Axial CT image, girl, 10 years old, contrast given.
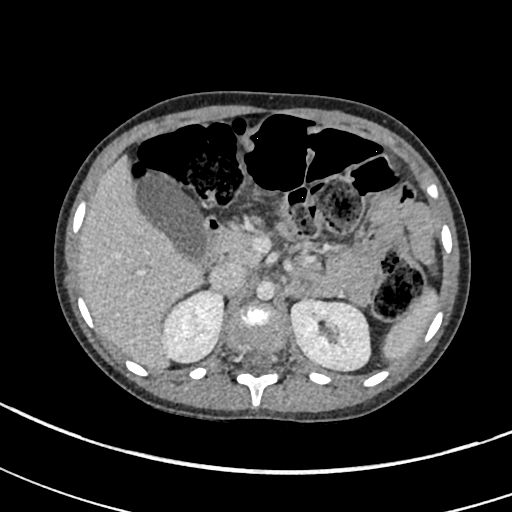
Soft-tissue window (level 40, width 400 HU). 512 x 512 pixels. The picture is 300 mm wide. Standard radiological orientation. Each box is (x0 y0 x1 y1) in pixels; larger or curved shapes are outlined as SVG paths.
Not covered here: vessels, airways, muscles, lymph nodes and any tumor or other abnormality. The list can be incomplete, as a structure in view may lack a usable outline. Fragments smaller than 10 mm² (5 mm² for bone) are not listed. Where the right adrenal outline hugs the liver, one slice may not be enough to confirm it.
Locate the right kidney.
Outline M202 290H213L221 294L223 318L219 336L215 346L206 356L191 363H178L170 359L163 350L162 325L168 312L178 302Z; 12.3 cm².
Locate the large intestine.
Outline M271 112L295 114L378 141L391 154L401 182L389 190L369 195L365 199L362 218L351 232L335 234L323 231L313 238L296 235L276 216L273 210L280 201L279 193L266 196L245 187L228 207L216 208L204 204L187 189L157 172L145 173L131 182L130 155L144 139L189 123L256 117Z; outline M390 246L401 249L423 269L427 284L421 296L401 318L393 322H384L372 315L370 306L373 289L380 274V261Z; 82.7 cm².
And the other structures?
Spinal canal: (242 349 271 375)
Liver: outline M123 154L127 157L130 198L135 210L163 237L172 252L197 267L205 280L204 285L172 303L163 315L159 325V344L170 364L162 369L141 365L100 332L90 315L79 280L78 251L84 218L102 176Z; 48.4 cm²
Gallbladder: outline M147 174H155L178 187L199 209L205 223L208 243L205 255L198 264L177 255L166 238L137 209L133 200L134 187L137 181Z; 13.7 cm²
Spleen: outline M428 287H432L436 290L437 305L427 327L419 340L404 356L396 361H387L384 358L382 351V344L385 336L391 326L404 317L418 303Z; 6.7 cm²
Pancreas: (219 231 262 265); 3.9 cm²
Duodenum: outline M208 215H213L220 223L226 227V231L221 240L215 264L208 271L204 272L200 266L208 253L210 243L208 227L205 221V217Z; 2.6 cm²
Small intestine: outline M404 180L415 188V201L425 203L430 209L435 234V273L400 245L391 243L378 258L377 275L365 309L337 296L290 298L286 285L294 268L288 241L276 231V223L280 222L290 233L305 241L350 243L366 217L371 197L398 188Z; 32.7 cm²
Left kidney: outline M302 300L339 301L356 307L364 315L369 329V360L352 371L329 369L310 360L296 341L290 318L291 306Z; 16.2 cm²
Bones: (73 203 84 231); (78 298 92 326); (126 361 146 375); (190 368 205 379); outline M240 374H249L255 378L267 374H275L277 376V379L273 383L268 384L263 388L259 399V403L257 405H254L252 402L250 388L246 384L240 383L237 380V377Z; (242 309 268 324); (310 372 330 384); (364 371 388 386); (425 313 442 341); (427 185 437 197); (441 226 451 252)
Skin surface: outline M221 90L330 96L377 108L401 122L422 142L457 198L467 228L471 258L469 292L459 326L441 356L413 385L363 417L341 423L309 425L263 419L213 421L161 411L145 404L112 380L83 349L62 312L54 278L56 225L66 193L85 159L107 135L146 108L185 94Z